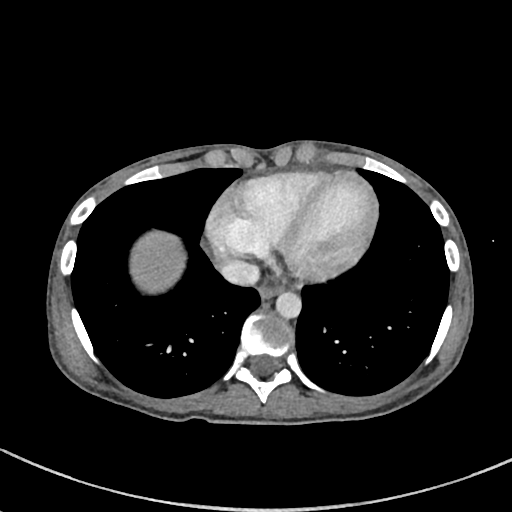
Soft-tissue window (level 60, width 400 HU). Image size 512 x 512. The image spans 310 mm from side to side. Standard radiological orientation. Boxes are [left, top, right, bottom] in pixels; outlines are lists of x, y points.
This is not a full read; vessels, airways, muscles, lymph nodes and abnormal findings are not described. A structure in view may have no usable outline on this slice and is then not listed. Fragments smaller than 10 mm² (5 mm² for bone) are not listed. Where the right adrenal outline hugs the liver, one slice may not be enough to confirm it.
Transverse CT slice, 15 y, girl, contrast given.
Structures:
Spinal canal: [250, 356, 277, 377]
Right lung: outline 201,168 235,168 240,172 211,204 197,245 228,284 252,288 259,297 259,303 241,324 229,366 214,381 192,393 156,397 123,383 94,350 72,292 78,235 94,209 115,192 139,182 162,180 with a hole 148,225 179,233 186,238 190,250 190,267 184,279 175,290 161,298 140,298 125,273 129,242 with a hole 169,343 172,353 166,354 165,347
Left lung: outline 363,170 400,182 426,205 441,232 449,284 437,330 419,364 388,389 370,395 347,395 320,386 304,372 296,348 296,325 302,311 303,289 328,284 349,272 364,257 374,239 380,219 380,201 373,185 361,173
Heart: outline 320,164 352,170 365,180 376,198 375,224 359,258 343,271 318,282 241,285 230,281 201,244 208,216 218,199 238,179 251,172 278,166
Esophagus: [259, 285, 285, 298]
Right breast: [111, 164, 147, 181]
Liver: outline 153,231 165,232 177,237 182,242 185,250 185,262 180,275 171,287 160,292 149,293 139,288 135,283 130,271 130,257 132,248 138,239
Skeleton: [60, 241, 75, 274]; outline 88,198 92,198 94,201 95,204 92,210 81,222 73,224 70,220 72,214 76,208; outline 73,309 77,312 81,320 91,344 93,356 96,360 94,360 85,350 76,333 71,317 71,311; outline 155,166 157,166 158,168 158,172 161,176 160,177 144,179 132,183 126,183 126,181 129,178 137,173; outline 253,315 260,316 252,323 252,328 260,333 261,338 265,343 274,349 287,346 286,350 277,356 268,353 248,353 236,369 237,371 241,368 247,369 251,375 260,382 272,381 276,374 283,369 286,369 290,373 290,379 278,384 268,394 264,402 259,398 253,388 247,382 238,379 234,372 229,378 224,379 233,366 237,354 242,350 242,331 244,324 247,319; outline 291,354 295,357 300,371 306,378 321,390 311,388 301,380 288,363 288,357; outline 366,158 384,164 391,168 397,172 405,181 400,181 378,171 365,168 364,166 366,163; outline 448,306 451,307 452,311 450,325 439,349 433,357 428,362 426,362 431,353 432,345 436,337 440,322; [430, 201, 448, 225]; [445, 240, 459, 270]
Outer skin contour: outline 297,140 338,142 382,154 420,177 449,206 469,252 474,298 469,338 452,372 421,398 390,413 361,420 300,425 237,425 161,419 102,399 73,383 59,369 50,352 46,287 56,238 76,202 104,178 162,152 207,144 266,148